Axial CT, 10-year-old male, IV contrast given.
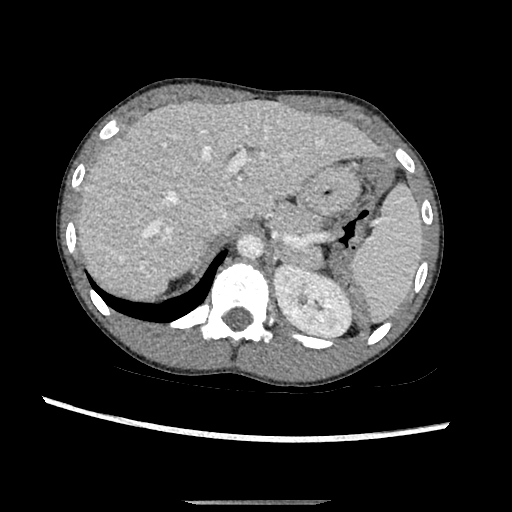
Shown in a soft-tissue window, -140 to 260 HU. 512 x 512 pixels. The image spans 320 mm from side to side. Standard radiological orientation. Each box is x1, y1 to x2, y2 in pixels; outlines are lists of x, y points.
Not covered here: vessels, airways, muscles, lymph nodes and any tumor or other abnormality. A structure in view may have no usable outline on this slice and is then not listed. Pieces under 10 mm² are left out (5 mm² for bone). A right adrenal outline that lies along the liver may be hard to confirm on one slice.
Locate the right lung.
Outline [222, 253, 224, 256, 215, 268, 211, 284, 203, 300, 180, 317, 170, 321, 151, 321, 149, 319, 141, 319, 139, 317, 127, 315, 111, 307, 96, 289, 98, 288, 106, 294, 120, 300, 157, 306, 167, 300, 177, 298, 189, 292, 204, 277, 214, 259]; about 8.1 cm² on this slice.
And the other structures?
Spinal canal: x1=225 y1=306 x2=250 y2=330
Liver: outline [249, 100, 274, 101, 300, 112, 352, 124, 366, 134, 384, 156, 349, 157, 318, 168, 264, 216, 244, 219, 210, 238, 194, 262, 170, 279, 153, 299, 124, 297, 104, 287, 86, 264, 80, 249, 78, 229, 84, 183, 100, 153, 140, 117, 162, 106, 185, 101, 232, 104]; about 132.6 cm² on this slice
Spleen: outline [399, 182, 408, 187, 415, 203, 422, 230, 422, 246, 407, 294, 388, 317, 375, 323, 370, 320, 366, 298, 351, 265, 363, 242, 372, 234, 384, 200]; about 23.9 cm² on this slice
Stomach: x1=298 y1=163 x2=361 y2=217; about 9.7 cm² on this slice
Pancreas: x1=266 y1=200 x2=323 y2=234; outline [274, 240, 278, 240, 291, 246, 302, 249, 307, 249, 315, 245, 320, 246, 325, 261, 325, 267, 323, 269, 313, 269, 310, 267, 287, 261, 276, 247]; about 8.9 cm² on this slice
Large intestine: outline [367, 159, 389, 162, 395, 168, 395, 176, 392, 184, 378, 200, 367, 224, 365, 236, 349, 264, 365, 300, 371, 323, 367, 329, 359, 329, 354, 322, 351, 300, 333, 277, 327, 257, 334, 240, 332, 223, 347, 213, 364, 192, 365, 186, 358, 166]; about 16.2 cm² on this slice
Right adrenal gland: outline [207, 243, 209, 244, 207, 253, 199, 269, 195, 274, 192, 274, 191, 269, 196, 263]
Left adrenal gland: x1=272 y1=249 x2=285 y2=265
Left kidney: outline [283, 264, 311, 270, 326, 276, 340, 286, 349, 299, 352, 313, 351, 322, 342, 334, 330, 338, 314, 336, 298, 329, 285, 318, 277, 302, 274, 284, 274, 272]; about 16.6 cm² on this slice
Skeleton: x1=65 y1=222 x2=76 y2=252; x1=72 y1=164 x2=84 y2=187; x1=90 y1=290 x2=109 y2=315; x1=100 y1=120 x2=118 y2=139; outline [239, 263, 250, 265, 266, 281, 268, 301, 265, 319, 261, 323, 264, 330, 271, 334, 267, 341, 262, 335, 257, 341, 244, 337, 235, 340, 231, 336, 217, 339, 205, 338, 201, 328, 208, 322, 207, 318, 204, 322, 188, 328, 176, 328, 170, 325, 203, 305, 206, 304, 211, 310, 212, 288, 217, 276, 223, 270] with a hole [237, 305, 249, 310, 254, 319, 240, 332, 232, 331, 220, 317, 225, 311]; x1=270 y1=318 x2=273 y2=322; outline [294, 334, 324, 339, 331, 342, 331, 344, 323, 348, 311, 348, 304, 345, 301, 341, 295, 338, 293, 336]; outline [385, 323, 389, 323, 390, 325, 386, 334, 375, 343, 368, 343, 368, 338, 373, 332]; outline [399, 149, 405, 152, 413, 161, 414, 170, 412, 172, 407, 170, 396, 157, 396, 152]; x1=414 y1=262 x2=427 y2=291; x1=421 y1=200 x2=432 y2=224
Outer skin contour: outline [172, 78, 218, 80, 264, 90, 327, 90, 355, 96, 380, 111, 414, 148, 431, 175, 439, 199, 443, 251, 437, 280, 425, 307, 408, 331, 385, 353, 341, 380, 315, 387, 280, 387, 231, 373, 173, 375, 153, 369, 132, 357, 86, 312, 66, 275, 56, 240, 56, 211, 64, 174, 82, 139, 108, 111, 140, 88]